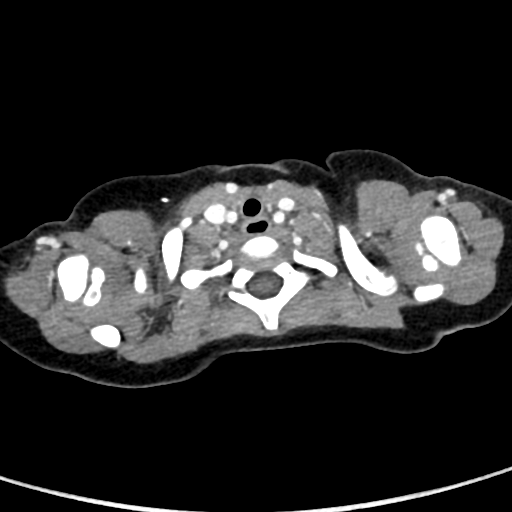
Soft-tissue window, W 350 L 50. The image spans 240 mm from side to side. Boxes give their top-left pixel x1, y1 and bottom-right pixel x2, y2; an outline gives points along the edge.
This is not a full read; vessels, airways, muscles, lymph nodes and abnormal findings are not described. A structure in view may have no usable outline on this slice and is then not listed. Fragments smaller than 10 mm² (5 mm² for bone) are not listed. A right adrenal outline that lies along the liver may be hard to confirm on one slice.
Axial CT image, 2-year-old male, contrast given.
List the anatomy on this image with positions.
Spinal canal at outline [261, 271, 273, 272, 280, 278, 282, 284, 279, 291, 275, 295, 265, 298, 258, 298, 254, 296, 249, 290, 249, 280, 255, 274]. Esophagus at x1=242 y1=218 x2=271 y2=235. Bones: outline [80, 255, 84, 256, 88, 263, 85, 287, 80, 296, 71, 301, 66, 299, 64, 296, 64, 292, 59, 282, 58, 268, 61, 262, 65, 259]; outline [94, 268, 99, 268, 103, 272, 104, 278, 99, 287, 100, 297, 98, 301, 93, 305, 86, 305, 84, 303, 84, 297, 92, 284, 92, 271]; outline [102, 325, 110, 325, 117, 330, 119, 334, 119, 342, 117, 345, 104, 345, 92, 336, 91, 331, 94, 328]; x1=135 y1=269 x2=145 y2=292; outline [175, 228, 179, 228, 181, 231, 182, 247, 177, 271, 173, 278, 171, 279, 168, 275, 166, 265, 164, 262, 162, 253, 162, 243, 167, 233]; outline [228, 260, 231, 261, 231, 268, 228, 271, 222, 274, 208, 276, 194, 288, 191, 289, 186, 287, 181, 281, 182, 275, 188, 270, 197, 269, 202, 271, 210, 271]; outline [283, 262, 289, 264, 297, 272, 304, 274, 307, 279, 303, 286, 279, 310, 276, 328, 269, 329, 265, 326, 256, 312, 233, 300, 229, 296, 229, 292, 232, 291, 241, 294, 248, 293, 259, 300, 273, 298, 279, 293, 284, 284, 284, 279, 274, 270]; x1=232 y1=268 x2=252 y2=287; outline [260, 236, 271, 238, 275, 241, 277, 247, 266, 256, 250, 255, 242, 249, 248, 241]; outline [295, 250, 301, 254, 316, 257, 330, 263, 336, 269, 335, 274, 330, 276, 315, 267, 311, 267, 296, 261, 294, 259]; outline [341, 226, 348, 231, 361, 254, 385, 277, 393, 278, 395, 289, 392, 292, 386, 295, 381, 295, 367, 290, 353, 277, 344, 259, 342, 251, 340, 239]; x1=415 y1=284 x2=442 y2=301; outline [433, 216, 446, 218, 452, 224, 456, 232, 460, 259, 454, 265, 443, 262, 426, 245, 422, 235, 421, 225, 427, 218]; x1=423 y1=256 x2=437 y2=270. Skin surface at outline [354, 148, 382, 152, 419, 172, 454, 178, 510, 196, 509, 313, 459, 331, 415, 353, 392, 353, 350, 343, 251, 351, 225, 357, 186, 380, 153, 387, 113, 387, 94, 383, 41, 367, 1, 347, 1, 243, 60, 218, 97, 186, 124, 176, 175, 172, 206, 164, 299, 158, 321, 165, 329, 155].